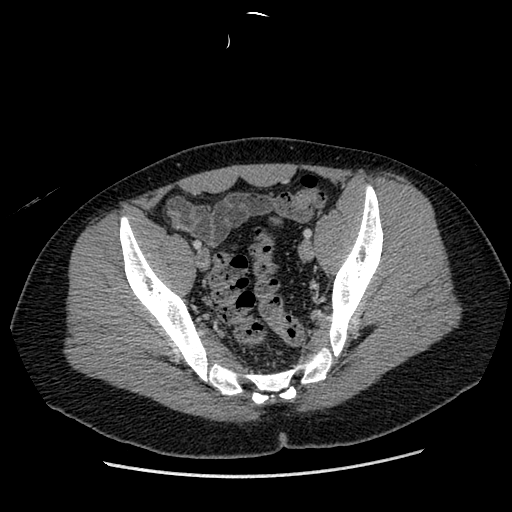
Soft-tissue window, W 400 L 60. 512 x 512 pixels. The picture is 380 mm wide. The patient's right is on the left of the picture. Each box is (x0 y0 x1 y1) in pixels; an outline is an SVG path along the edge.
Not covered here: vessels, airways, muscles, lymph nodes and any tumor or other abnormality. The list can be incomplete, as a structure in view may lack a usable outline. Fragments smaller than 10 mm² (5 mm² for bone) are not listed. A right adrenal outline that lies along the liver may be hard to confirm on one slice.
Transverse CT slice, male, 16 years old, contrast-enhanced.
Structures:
| Label | Position |
|---|---|
| Small intestine | outline M232 193H266L268 199L262 215H253L246 219L215 250L206 247L178 229L168 218L166 201L174 194L185 196L197 206L210 207Z |
| Large intestine | outline M303 170H311L332 182L331 194L325 207L318 209L310 222L285 218L275 235L273 251L283 304L303 324L305 341L294 347L268 328L261 342L244 345L236 341L210 311L207 276L212 255L219 251L246 252L251 232L265 217L272 197L290 188Z |
| Skeleton | outline M123 218L127 220L152 271L184 303L205 350L207 369L209 371L217 365L232 372L241 389L238 393H223L209 379L204 380L182 353L176 350L175 343L134 293L126 276L120 241V224Z; outline M290 370H292L293 373L289 379L288 384L285 387H281L274 390L261 389L249 378L250 375L267 376Z; (252 393 266 403); (281 387 295 398); outline M323 349H326L331 355V362L325 373V376L317 381L304 383L302 380L305 374L307 364Z; outline M369 187L374 191L377 199L382 231L379 263L348 320L343 346L335 355L330 341L334 280L356 241L364 211L366 190Z |
| Outer skin contour | outline M255 136L296 138L381 154L436 179L460 199L488 238L510 279L509 297L499 332L477 381L442 407L377 439L324 449H285L261 457L226 461L157 455L105 437L57 411L46 401L32 379L12 332L16 304L45 244L80 206L133 172L192 146Z |